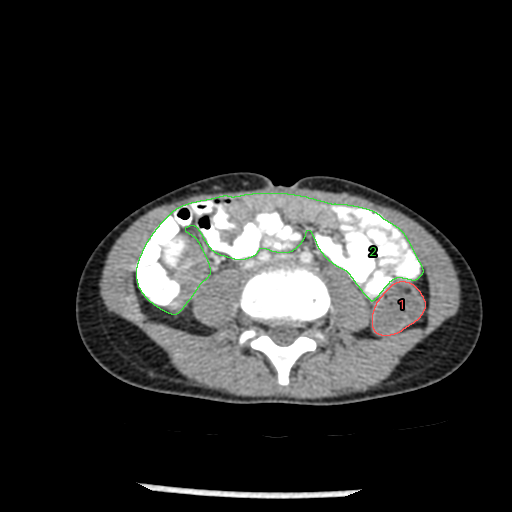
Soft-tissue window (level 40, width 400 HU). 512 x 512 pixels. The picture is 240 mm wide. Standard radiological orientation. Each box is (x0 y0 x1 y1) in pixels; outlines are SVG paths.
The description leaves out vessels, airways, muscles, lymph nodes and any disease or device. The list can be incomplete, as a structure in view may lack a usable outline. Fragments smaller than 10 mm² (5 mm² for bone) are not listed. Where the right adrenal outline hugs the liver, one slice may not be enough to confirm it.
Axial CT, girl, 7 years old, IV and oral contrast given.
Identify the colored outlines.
1: large intestine
2: small intestine
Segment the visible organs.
Small intestine: outline M252 193H287L372 210L404 233L423 272L415 280L393 279L371 301L345 270L323 255L309 230L292 251L260 248L251 257L234 259L211 250L198 229L190 225L185 230L199 242L209 263L210 274L176 314L150 302L138 287L136 267L146 242L159 224L173 210L185 204L223 195L233 197Z; 40.6 cm²
Large intestine: outline M399 281L409 282L420 291L425 301V308L417 320L401 331L390 335L378 334L372 327V313L374 307L383 293L392 284Z; 4.7 cm²
Bones: (240 330 255 342); outline M274 268L299 270L317 277L325 286L329 296L330 303L325 313L314 319L300 320L289 316L254 317L244 311L241 300L246 284L254 276L262 272L267 273Z; outline M262 335H266L276 345L282 347L291 345L301 336L312 339L316 343V346L313 350L303 352L295 360L289 369L287 384L282 385L278 381V371L269 357L261 350L253 348L250 344L253 340Z
Skin surface: outline M230 173L256 174L284 184L317 176L340 178L389 196L431 223L462 255L479 290L481 326L466 359L450 374L425 387L335 405L213 401L143 389L109 373L88 351L76 319L78 285L91 254L115 226L145 204L193 182Z